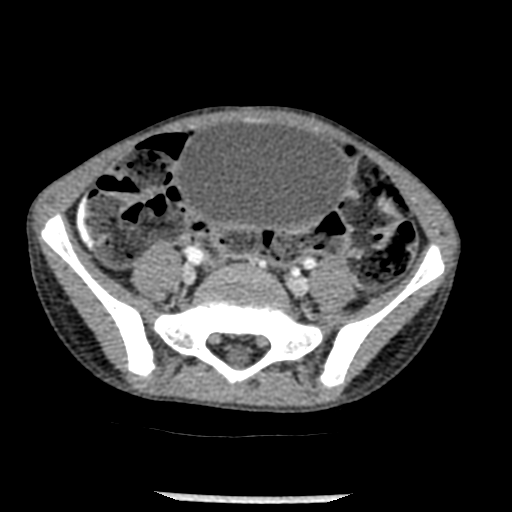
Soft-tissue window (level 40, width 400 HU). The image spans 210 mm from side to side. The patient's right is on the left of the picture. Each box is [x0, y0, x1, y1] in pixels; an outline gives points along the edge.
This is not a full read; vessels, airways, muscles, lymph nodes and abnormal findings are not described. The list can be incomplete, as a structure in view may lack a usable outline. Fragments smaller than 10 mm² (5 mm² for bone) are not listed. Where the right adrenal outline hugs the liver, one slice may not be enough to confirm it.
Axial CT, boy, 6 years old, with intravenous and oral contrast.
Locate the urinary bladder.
Outline 234,120 285,122 317,133 339,146 350,161 350,180 336,206 309,225 287,228 230,227 211,223 194,214 179,186 178,167 182,153 200,131.
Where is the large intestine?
Outline 190,127 197,130 178,156 177,190 186,208 197,219 224,229 296,230 325,218 342,202 350,188 353,160 345,144 356,145 389,176 413,216 418,247 409,268 389,286 369,292 356,287 341,261 331,255 309,254 289,267 275,267 260,259 237,257 215,264 207,263 205,254 192,245 163,244 128,267 111,267 98,261 87,249 77,227 76,209 82,194 139,139 157,132.
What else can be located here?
Bones: outline 56,215 61,218 73,252 89,275 112,297 133,308 139,314 145,338 152,351 154,365 147,375 140,375 128,368 126,347 111,314 84,280 42,237 41,233 46,223; outline 211,302 279,310 297,324 317,328 321,340 296,359 273,361 250,376 231,382 211,364 175,349 154,328 155,321 162,315 179,314 with a hole 213,331 263,335 270,341 271,348 251,367 234,370 205,347 205,339; outline 433,245 439,250 444,266 443,271 399,302 368,332 349,363 341,383 332,386 325,385 321,380 321,376 340,330 349,323 372,316 395,299 414,277 428,250
Skin surface: outline 245,105 299,108 336,122 384,151 422,181 445,206 457,229 460,250 455,278 443,313 430,337 408,365 389,382 338,409 306,414 255,413 154,401 130,395 96,378 71,355 50,325 36,293 27,248 27,219 33,202 49,184 102,150 151,132 184,113 213,106